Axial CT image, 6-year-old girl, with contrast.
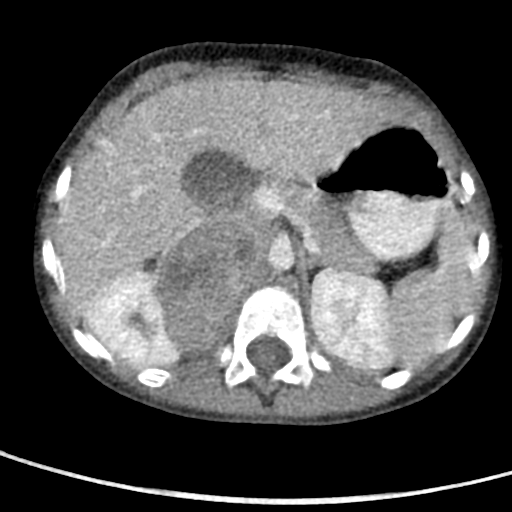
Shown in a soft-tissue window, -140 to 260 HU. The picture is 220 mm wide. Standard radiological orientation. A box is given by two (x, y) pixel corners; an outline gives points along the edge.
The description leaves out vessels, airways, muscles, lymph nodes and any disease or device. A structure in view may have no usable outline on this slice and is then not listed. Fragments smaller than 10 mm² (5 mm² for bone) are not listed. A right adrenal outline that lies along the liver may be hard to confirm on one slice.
On this slice:
- Vertebral canal: (248, 339)-(287, 370)
- Liver: outline (200, 80) (274, 81) (344, 90) (397, 106) (410, 113) (418, 123) (387, 122) (370, 129) (333, 162) (318, 167) (308, 182) (266, 174) (244, 156) (221, 145) (207, 144) (194, 149) (183, 160) (178, 179) (186, 198) (203, 211) (180, 225) (165, 244) (141, 265) (121, 271) (100, 285) (89, 298) (80, 320) (75, 321) (70, 315) (66, 296) (62, 235) (71, 196) (84, 163) (110, 128) (143, 101) (178, 84)
- Gallbladder: outline (206, 147) (223, 148) (246, 160) (259, 174) (258, 185) (240, 197) (226, 196) (211, 206) (194, 202) (182, 187) (182, 167) (192, 153)
- Spleen: outline (449, 204) (465, 216) (470, 228) (468, 265) (472, 298) (441, 348) (413, 364) (400, 365) (396, 361) (389, 332) (392, 295) (404, 277) (438, 265) (438, 237)
- Stomach: outline (394, 123) (409, 124) (423, 131) (437, 149) (457, 189) (446, 202) (430, 241) (407, 257) (388, 261) (373, 256) (361, 244) (343, 211) (313, 187) (312, 178) (318, 170) (332, 165) (364, 135)
- Pancreas: outline (283, 184) (299, 188) (330, 205) (343, 218) (351, 235) (376, 262) (377, 270) (366, 274) (329, 265) (320, 254) (310, 231) (283, 196) (280, 188)
- Left adrenal: (308, 256)-(323, 268)
- Right kidney: outline (131, 270) (143, 270) (153, 278) (164, 329) (178, 353) (178, 360) (173, 365) (148, 366) (124, 361) (96, 337) (86, 321) (86, 309) (93, 296) (110, 280)
- Left kidney: outline (324, 269) (372, 277) (384, 286) (388, 295) (388, 338) (393, 353) (390, 365) (377, 368) (350, 362) (330, 352) (319, 341) (311, 321) (311, 294) (316, 274)
- Bone: (42, 240)-(61, 282); (55, 167)-(70, 199); (74, 329)-(111, 360); (138, 368)-(169, 386); outline (268, 287) (278, 287) (297, 302) (305, 334) (305, 350) (309, 355) (315, 351) (328, 363) (329, 369) (319, 369) (309, 358) (307, 362) (312, 376) (307, 385) (303, 381) (293, 383) (275, 379) (275, 373) (292, 359) (293, 354) (284, 340) (268, 330) (254, 337) (245, 348) (246, 357) (254, 368) (254, 375) (231, 386) (226, 381) (226, 371) (231, 360) (223, 362) (221, 354) (227, 347) (232, 353) (234, 351) (234, 336) (245, 302) (255, 292); (381, 370)-(410, 388); outline (469, 315) (473, 316) (473, 322) (464, 337) (456, 345) (439, 350) (449, 340) (461, 322); (461, 172)-(474, 196); (477, 232)-(488, 264)
- Body surface (skin): outline (199, 40) (299, 44) (376, 60) (415, 80) (452, 116) (493, 189) (501, 221) (503, 263) (499, 296) (489, 327) (468, 362) (441, 388) (395, 411) (338, 425) (288, 427) (217, 423) (169, 414) (112, 391) (87, 373) (58, 342) (38, 305) (28, 261) (30, 213) (44, 169) (88, 103) (118, 71) (159, 48)